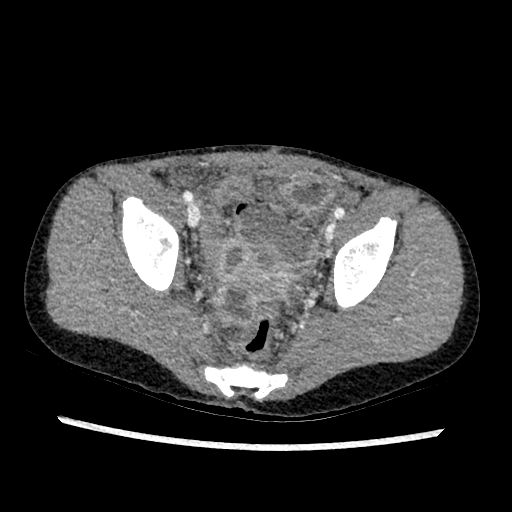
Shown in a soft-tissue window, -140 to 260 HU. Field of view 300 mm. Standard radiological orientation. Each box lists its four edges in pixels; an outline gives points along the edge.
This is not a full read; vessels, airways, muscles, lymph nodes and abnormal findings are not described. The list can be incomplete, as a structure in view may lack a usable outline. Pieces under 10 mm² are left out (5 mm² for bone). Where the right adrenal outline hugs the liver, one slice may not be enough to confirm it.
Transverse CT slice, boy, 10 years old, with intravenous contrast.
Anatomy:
Small bowel: outline (234, 175) (249, 178) (259, 196) (275, 202) (288, 217) (310, 227) (317, 239) (313, 265) (290, 283) (288, 297) (261, 302) (252, 321) (246, 325) (227, 324) (219, 318) (214, 301) (218, 280) (206, 261) (200, 238) (202, 213) (212, 201) (215, 187) (222, 179); left=280, top=171, right=334, bottom=211
Rectum: left=241, top=315, right=272, bottom=360
Bone: outline (129, 197) (141, 200) (149, 210) (162, 217) (177, 234) (178, 256) (174, 275) (171, 283) (164, 290) (156, 290) (149, 286) (140, 278) (129, 260) (122, 237) (122, 204); outline (244, 365) (254, 371) (264, 372) (268, 375) (285, 374) (287, 376) (287, 380) (283, 386) (274, 388) (262, 398) (257, 398) (254, 395) (259, 389) (258, 387) (245, 387) (237, 385) (231, 385) (229, 387) (233, 391) (233, 394) (227, 396) (213, 382) (206, 379) (204, 372) (207, 367) (223, 369) (236, 368); outline (381, 217) (388, 217) (396, 222) (393, 248) (385, 271) (376, 286) (362, 300) (344, 308) (337, 302) (333, 288) (335, 257) (347, 242) (371, 229)
Body surface (skin): outline (229, 144) (270, 144) (320, 152) (407, 182) (443, 205) (465, 236) (479, 286) (477, 326) (463, 354) (445, 370) (424, 381) (360, 405) (307, 417) (271, 417) (191, 403) (84, 369) (55, 355) (30, 325) (24, 304) (24, 279) (34, 236) (57, 191) (73, 176) (101, 162)